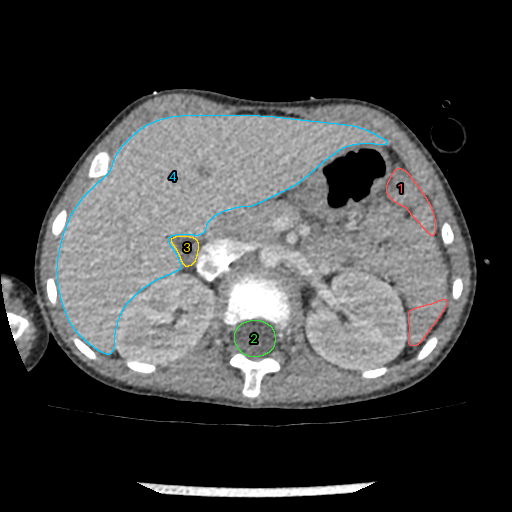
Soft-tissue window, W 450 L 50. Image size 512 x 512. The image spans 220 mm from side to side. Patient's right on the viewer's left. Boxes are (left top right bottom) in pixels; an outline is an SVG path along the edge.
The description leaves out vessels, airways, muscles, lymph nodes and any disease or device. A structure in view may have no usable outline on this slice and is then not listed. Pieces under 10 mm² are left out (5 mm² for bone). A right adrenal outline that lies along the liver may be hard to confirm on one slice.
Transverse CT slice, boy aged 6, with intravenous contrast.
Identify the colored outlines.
1: large intestine
2: spinal canal
3: gallbladder
4: liver
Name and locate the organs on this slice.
- Liver: outline M180 115H259L345 124L368 130L387 143H359L343 147L288 189L254 205L218 213L207 223L203 233L169 237L180 268L150 283L126 304L117 321L114 348L106 354L74 330L64 311L56 273L62 235L74 208L108 172L121 146L145 125Z
- Right kidney: outline M177 274L193 276L214 293L213 312L202 335L186 353L164 363L137 361L123 356L117 349L116 335L127 306L150 285Z
- Gallbladder: (171 236 198 266)
- Duodenum: (209 209 275 241)
- Spinal canal: (234 320 275 356)
- Pancreas: (253 200 299 230)
- Stomach: outline M355 145L378 146L388 154L390 171L379 190L342 217L332 221L301 209L291 196L295 188L333 156Z
- Small intestine: outline M382 204L402 208L443 252L447 262V290L443 296L411 307L389 276L363 270H333L324 261L302 251L305 245L319 238L356 228L371 209Z
- Left kidney: outline M348 272L384 281L401 302L406 323L405 340L396 356L383 365L363 369L337 365L320 356L308 339L306 316L319 306L331 310L345 326L355 328L359 325L358 317L338 301L331 288V282L337 275Z
- Large intestine: outline M396 168L405 170L411 176L429 202L435 219V232L433 235H430L405 207L396 203L388 196L386 192V185L391 174Z; outline M441 299L446 300V305L437 320L418 344L410 345L408 343L409 310L419 306L430 304Z
- Bones: (8 314 27 338); (46 278 56 303); (52 210 66 235); (74 338 95 358); (89 152 109 177); (127 361 154 373); (225 277 289 324); outline M238 353L252 361H260L266 358H271L279 364V369L277 371L267 372L262 376L259 384V393L254 397L244 395L243 389L246 375L239 367L233 366L230 363V360Z; (363 367 386 378); (418 337 436 359); (441 223 453 243); (452 278 462 298)
- Skin surface: outline M179 88L275 103L311 98L360 100L396 116L429 149L459 205L477 267L473 300L463 328L449 352L430 373L400 391L357 403L319 409H245L124 391L99 381L57 351L37 357H28L21 351L1 309L4 305L1 282L21 278L31 270L40 229L50 203L94 139L133 102L149 94Z